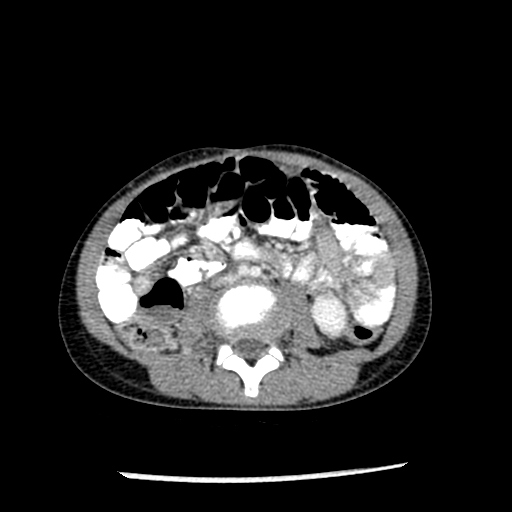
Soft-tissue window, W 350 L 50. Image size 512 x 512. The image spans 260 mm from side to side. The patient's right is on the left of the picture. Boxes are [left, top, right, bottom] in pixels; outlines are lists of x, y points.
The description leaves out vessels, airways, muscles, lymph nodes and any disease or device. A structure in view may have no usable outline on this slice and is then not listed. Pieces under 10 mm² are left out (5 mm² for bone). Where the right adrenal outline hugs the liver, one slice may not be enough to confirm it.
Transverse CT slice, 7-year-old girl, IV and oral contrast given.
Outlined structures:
The small bowel is at outline 232,154 254,154 328,170 360,196 381,225 396,266 395,303 385,323 369,326 356,321 347,302 340,296 329,291 289,287 271,265 262,261 239,263 203,283 190,286 185,293 184,311 171,325 150,317 127,318 117,323 106,318 98,300 95,274 102,250 127,203 143,187 167,172. Large bowel at outline 139,319 152,320 163,325 170,337 176,342 177,348 174,350 168,348 159,352 140,352 130,348 114,333 115,326; outline 351,322 355,322 370,328 383,328 383,330 373,341 366,344 357,345 348,341 344,335 348,325. Left kidney: outline 324,295 328,295 337,299 343,305 346,312 346,327 344,331 337,336 332,336 323,331 317,325 313,317 312,306 320,296. Bone: outline 224,345 227,345 234,354 241,358 248,366 252,368 261,358 269,353 269,350 272,347 276,348 280,352 282,359 278,361 278,365 275,369 270,370 263,375 258,383 257,394 255,396 248,396 245,394 244,381 237,372 232,369 227,369 221,364 217,363 220,348; outline 244,285 248,287 252,285 260,286 267,289 273,296 274,301 264,312 264,315 260,320 239,324 234,327 228,327 218,315 220,312 218,305 227,291. Body surface (skin) at outline 274,144 309,148 355,170 383,190 407,218 421,244 431,284 429,328 413,361 394,379 366,395 339,405 304,411 162,407 121,397 89,379 75,365 65,347 59,326 58,300 70,254 92,217 125,185 172,156 196,149 244,152.